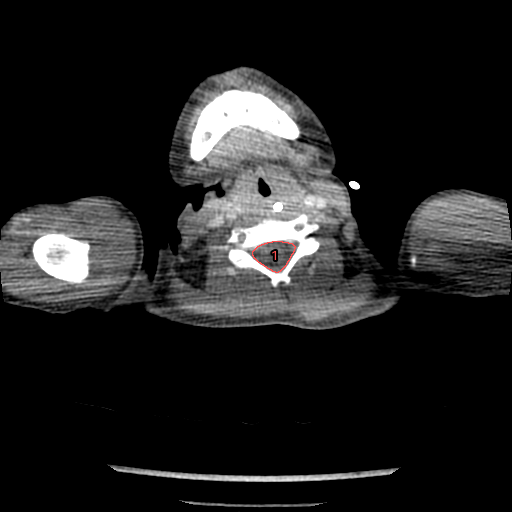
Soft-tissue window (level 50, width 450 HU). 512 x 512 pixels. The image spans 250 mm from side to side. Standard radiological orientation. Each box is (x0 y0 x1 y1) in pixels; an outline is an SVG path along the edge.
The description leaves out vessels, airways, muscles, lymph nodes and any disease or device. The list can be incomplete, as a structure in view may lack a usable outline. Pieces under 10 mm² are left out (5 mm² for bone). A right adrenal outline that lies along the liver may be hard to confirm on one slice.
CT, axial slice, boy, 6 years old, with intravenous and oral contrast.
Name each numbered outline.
1: spinal canal
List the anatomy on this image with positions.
Spinal canal: (252 241 295 272). Bones at (33 233 89 282); outline M230 90L258 93L269 99L292 120L298 130L297 135L289 139L278 137L270 130L252 124H234L204 157L199 160L193 158L190 152L191 138L202 110L218 96Z; outline M301 214L307 216L306 223L308 225H317V228L306 234L303 239L312 238L319 245L314 252L301 256L295 262L287 273L288 282L281 279L274 285L271 278L265 273L252 267L237 266L229 258L231 250L242 249L266 269L276 274L281 273L296 252L300 244L298 240H273L262 242L256 247H242L244 243L242 240L231 239L232 231L238 227L246 229L257 226L263 220L289 221Z; (411 253 418 264). Skin surface at outline M234 68H252L270 76L298 96L319 119L333 149L327 166L349 190L353 214L363 239L383 259L395 254L412 213L433 194L458 188L500 200L510 209V290L489 297L412 293L382 313L329 329L278 324L202 327L166 319L135 307L51 313L23 307L1 297V223L25 208L103 196L122 204L142 228L165 224L173 229L189 206L199 208L206 190L197 184L180 183L170 169L168 158L172 136L180 113L194 89L207 78Z.